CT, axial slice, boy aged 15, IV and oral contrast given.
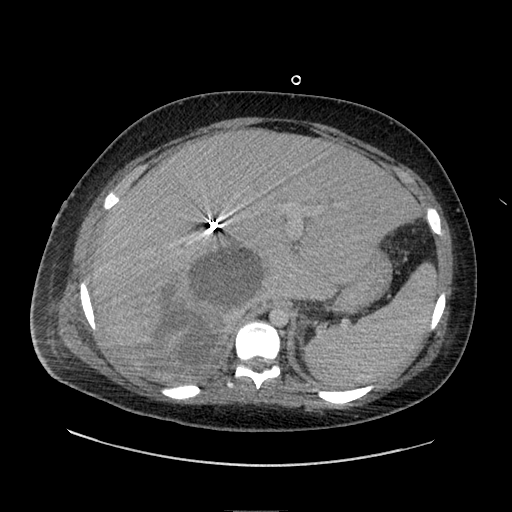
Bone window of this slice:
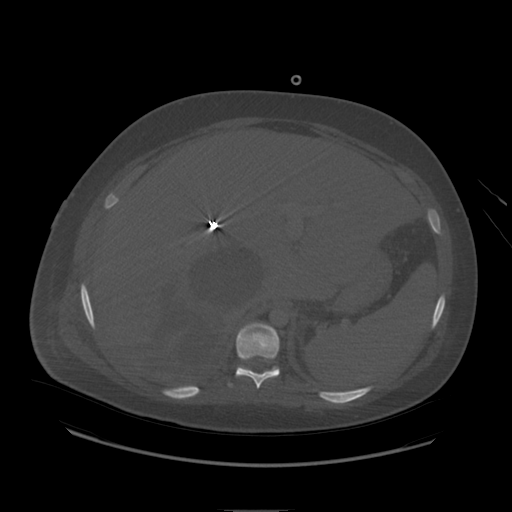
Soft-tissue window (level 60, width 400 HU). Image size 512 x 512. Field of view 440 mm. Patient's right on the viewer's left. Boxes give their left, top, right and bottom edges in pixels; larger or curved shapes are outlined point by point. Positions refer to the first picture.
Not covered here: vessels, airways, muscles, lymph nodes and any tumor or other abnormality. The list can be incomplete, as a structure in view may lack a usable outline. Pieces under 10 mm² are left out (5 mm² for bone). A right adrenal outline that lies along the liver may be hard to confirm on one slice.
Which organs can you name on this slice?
Liver, vertebral canal, spleen and stomach.
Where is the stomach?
Outline (378, 249) (384, 251) (392, 266) (392, 278) (387, 291) (357, 311) (349, 313) (330, 313) (328, 310) (334, 299) (368, 265).
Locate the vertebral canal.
At left=249, top=356, right=265, bottom=369.
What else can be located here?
Liver: outline (239, 130) (320, 138) (353, 150) (401, 184) (416, 200) (421, 213) (419, 217) (387, 232) (375, 245) (363, 267) (335, 296) (328, 299) (267, 299) (238, 319) (206, 377) (190, 385) (155, 383) (130, 368) (100, 328) (90, 287) (96, 242) (115, 204) (145, 173) (194, 142)
Spleen: outline (427, 262) (435, 268) (433, 307) (421, 338) (403, 362) (384, 377) (362, 385) (333, 386) (316, 380) (304, 357) (308, 342) (328, 326) (353, 324) (387, 304) (412, 273)
Bone: outline (82, 284) (85, 285) (90, 298) (90, 303) (94, 316) (94, 328) (90, 325) (81, 303) (80, 287); left=104, top=193, right=118, bottom=208; left=163, top=385, right=199, bottom=399; outline (239, 366) (250, 369) (259, 374) (266, 370) (270, 370) (274, 366) (276, 366) (279, 369) (279, 374) (275, 377) (265, 379) (257, 388) (254, 381) (249, 376) (237, 376) (235, 374) (236, 369); left=236, top=322, right=279, bottom=359; outline (368, 386) (371, 386) (371, 388) (363, 395) (341, 404) (330, 402) (319, 395) (319, 393) (322, 391) (347, 391) (364, 388); left=427, top=209, right=440, bottom=233; outline (442, 294) (445, 299) (444, 308) (439, 320) (433, 328) (431, 326) (433, 311) (439, 297)
Body surface (skin): outline (230, 90) (295, 92) (373, 108) (417, 135) (443, 167) (469, 223) (477, 265) (477, 294) (465, 349) (446, 381) (425, 399) (391, 415) (346, 427) (285, 433) (216, 431) (125, 411) (61, 383) (41, 364) (30, 335) (30, 305) (52, 224) (68, 195) (107, 146) (144, 115) (182, 98)